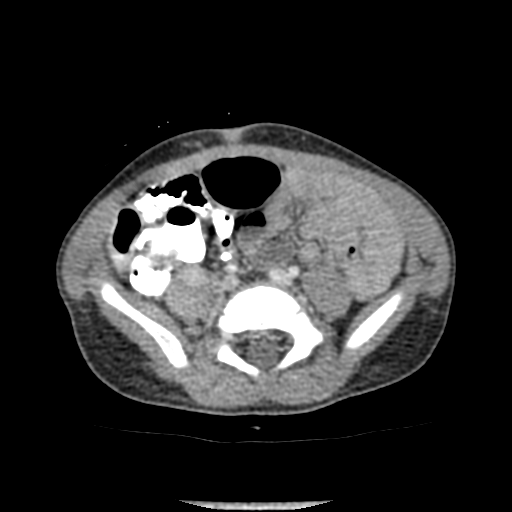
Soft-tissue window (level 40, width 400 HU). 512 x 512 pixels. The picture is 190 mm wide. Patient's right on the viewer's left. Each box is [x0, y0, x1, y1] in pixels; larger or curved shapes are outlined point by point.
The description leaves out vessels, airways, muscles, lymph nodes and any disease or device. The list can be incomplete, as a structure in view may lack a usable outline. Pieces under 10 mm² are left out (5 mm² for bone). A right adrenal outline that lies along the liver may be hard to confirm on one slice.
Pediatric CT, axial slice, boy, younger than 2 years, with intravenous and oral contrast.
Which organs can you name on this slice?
Small intestine and large intestine.
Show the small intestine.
Outline 289,164 335,171 356,178 374,187 389,202 403,230 405,253 398,275 383,293 357,302 344,274 327,263 292,263 271,269 233,263 190,264 174,272 159,295 146,296 133,288 127,270 145,228 144,217 133,202 140,189 185,171 195,171 205,196 217,208 229,213 259,212 266,209 280,192 285,167.
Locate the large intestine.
Outline 125,204 133,206 138,211 142,217 143,225 135,240 127,269 122,273 118,273 113,268 109,260 105,243 117,211; outline 242,154 270,159 282,170 283,181 280,188 265,205 258,209 240,211 218,205 206,193 200,178 200,168 207,162 220,157.
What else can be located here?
- Skeleton: outline 105,285 111,286 134,309 169,331 178,340 186,362 181,366 175,366 172,364 157,341 138,322 103,298 102,290; [217, 345, 257, 374]; outline 256,286 274,287 291,296 299,306 299,311 306,315 313,327 321,334 321,340 305,357 287,365 282,364 293,347 295,338 289,332 279,328 245,329 232,333 226,333 221,329 219,320 228,302 238,293; outline 391,298 396,298 397,303 393,311 385,321 365,341 354,347 349,346 348,342 359,326
- Outer skin contour: outline 242,123 290,125 339,143 410,185 440,215 449,230 455,251 453,295 447,322 435,349 414,372 385,387 314,411 232,417 192,413 135,401 110,388 88,366 76,342 56,277 58,253 69,228 92,197 145,150 188,131